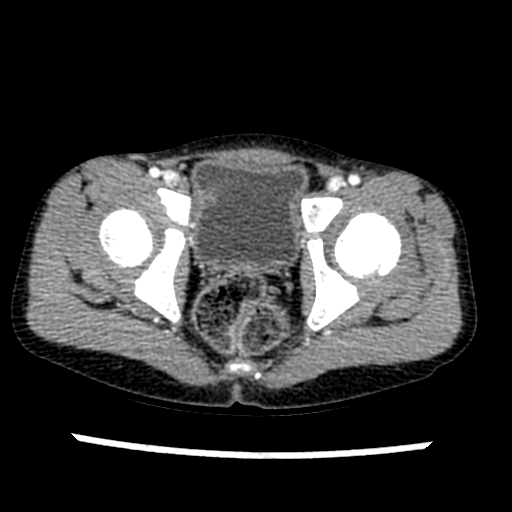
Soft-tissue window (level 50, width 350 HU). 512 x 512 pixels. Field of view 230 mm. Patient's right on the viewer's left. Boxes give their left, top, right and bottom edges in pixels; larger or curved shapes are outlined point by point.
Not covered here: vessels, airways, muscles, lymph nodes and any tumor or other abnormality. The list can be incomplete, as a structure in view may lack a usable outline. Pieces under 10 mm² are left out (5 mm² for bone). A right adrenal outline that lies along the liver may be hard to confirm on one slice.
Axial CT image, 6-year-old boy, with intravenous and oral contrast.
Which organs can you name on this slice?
Urinary bladder, rectum, right femoral head and left femoral head.
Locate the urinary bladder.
Outline (204, 160) (247, 166) (296, 165) (305, 171) (306, 182) (295, 201) (299, 250) (291, 263) (212, 267) (198, 261) (194, 250) (195, 225) (204, 200) (194, 183) (193, 171); 21.4 cm².
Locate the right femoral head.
Outline (121, 209) (127, 209) (137, 213) (142, 218) (151, 237) (151, 248) (148, 255) (143, 261) (133, 266) (123, 266) (114, 262) (102, 245) (99, 236) (104, 218) (108, 214); 4.7 cm².
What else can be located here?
- Rectum: outline (238, 268) (259, 271) (265, 278) (267, 295) (283, 308) (287, 317) (285, 335) (264, 353) (245, 356) (220, 354) (200, 337) (192, 322) (191, 308) (200, 291) (214, 279); 12.9 cm²
- Left femoral head: outline (360, 214) (382, 216) (397, 231) (400, 241) (399, 255) (393, 267) (385, 273) (370, 277) (354, 277) (344, 270) (338, 262) (335, 251) (336, 240) (348, 223); 6.7 cm²
- Other bones: outline (168, 228) (180, 231) (185, 240) (173, 276) (173, 289) (179, 313) (178, 319) (174, 322) (134, 293) (135, 281) (163, 249) (166, 237) (165, 231); outline (159, 188) (171, 190) (187, 196) (190, 199) (187, 224) (184, 225) (173, 220) (166, 213) (166, 207) (161, 202) (161, 198) (157, 192); left=230, top=364, right=249, bottom=369; outline (316, 197) (338, 198) (341, 200) (342, 206) (321, 231) (309, 232) (306, 229) (302, 217) (301, 202) (304, 198); outline (318, 238) (322, 241) (323, 258) (326, 265) (355, 286) (358, 300) (325, 325) (318, 329) (313, 329) (307, 321) (315, 301) (316, 287) (312, 260) (307, 243) (310, 240)
- Skin surface: outline (237, 133) (278, 134) (307, 140) (349, 156) (408, 171) (446, 194) (456, 207) (465, 230) (476, 301) (475, 329) (463, 351) (433, 374) (408, 385) (328, 405) (267, 410) (200, 407) (135, 395) (59, 367) (26, 349) (12, 324) (12, 290) (30, 221) (49, 187) (74, 166) (97, 156) (159, 150) (209, 136)